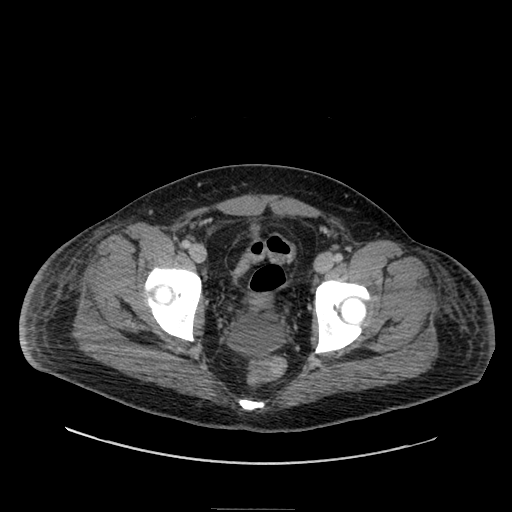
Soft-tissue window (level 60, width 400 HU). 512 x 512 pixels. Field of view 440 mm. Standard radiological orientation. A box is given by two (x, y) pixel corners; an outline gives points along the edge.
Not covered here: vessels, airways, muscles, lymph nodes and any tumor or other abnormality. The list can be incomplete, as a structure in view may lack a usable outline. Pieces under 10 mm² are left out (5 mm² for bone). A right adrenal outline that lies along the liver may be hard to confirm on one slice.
Pediatric CT, axial slice, 15-year-old male, IV and oral contrast given.
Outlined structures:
Large intestine: outline (256, 223) (263, 239) (273, 232) (278, 232) (296, 247) (296, 255) (290, 263) (284, 265) (289, 280) (284, 288) (276, 292) (271, 307) (247, 315) (250, 311) (247, 294) (248, 281) (252, 273) (258, 267) (267, 264) (269, 260) (265, 257) (262, 261) (253, 263) (237, 282) (232, 275) (248, 245) (249, 229). Rectum: outline (269, 356) (280, 356) (285, 360) (286, 366) (283, 374) (273, 381) (257, 384) (249, 383) (247, 378) (248, 364) (254, 359). The right femoral head is at outline (161, 287) (167, 288) (170, 291) (170, 299) (168, 301) (159, 301) (155, 298) (156, 291). The left femoral head is at outline (350, 298) (358, 299) (365, 307) (365, 316) (361, 321) (348, 321) (343, 318) (340, 312) (342, 305) (345, 301). Other bones at outline (155, 268) (185, 269) (193, 272) (200, 279) (200, 297) (194, 313) (192, 340) (186, 340) (168, 333) (153, 316) (152, 309) (148, 304) (149, 297) (159, 302) (168, 302) (171, 299) (171, 291) (167, 287) (161, 286) (156, 290) (154, 288) (147, 290) (145, 288) (146, 280); outline (241, 400) (261, 402) (263, 405) (261, 407) (246, 409) (240, 404); outline (330, 280) (363, 286) (369, 298) (359, 299) (350, 297) (339, 307) (333, 306) (333, 309) (342, 321) (357, 323) (361, 331) (354, 340) (342, 348) (316, 352) (319, 339) (318, 322) (315, 312) (316, 290) (323, 282). Outer skin contour: outline (235, 164) (275, 164) (329, 176) (371, 200) (418, 242) (461, 263) (483, 287) (493, 316) (495, 341) (480, 377) (466, 387) (412, 407) (305, 431) (261, 433) (245, 429) (213, 429) (141, 411) (40, 371) (27, 361) (18, 338) (20, 310) (32, 279) (55, 250) (156, 188) (196, 172).